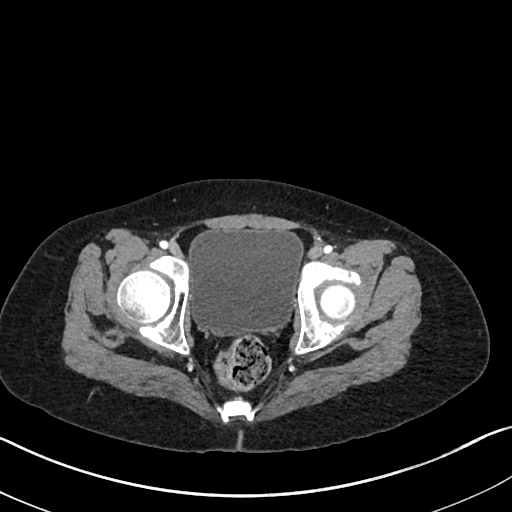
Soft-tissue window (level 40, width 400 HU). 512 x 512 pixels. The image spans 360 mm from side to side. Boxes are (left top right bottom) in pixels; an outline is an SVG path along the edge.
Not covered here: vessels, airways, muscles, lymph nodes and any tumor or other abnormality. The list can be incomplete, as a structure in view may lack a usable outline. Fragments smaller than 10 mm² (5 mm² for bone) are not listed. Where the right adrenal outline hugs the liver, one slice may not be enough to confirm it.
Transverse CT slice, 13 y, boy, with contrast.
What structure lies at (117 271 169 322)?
Right femoral head.
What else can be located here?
- Urinary bladder: outline M209 230H279L298 237L302 254L291 313L282 327L228 335L206 329L196 322L191 299L190 248L197 235Z
- Rectum: outline M247 334L256 336L265 344L271 355V369L266 377L251 389L246 391L226 389L216 379L213 362L221 349L226 350L233 340Z
- Left femoral head: (321 285 354 318)
- Other bones: outline M163 256H171L181 260L186 264L188 269L187 299L183 317V335L187 344L186 353H181L161 345L140 332V328L142 327H155L172 311L174 305L176 286L174 280L167 274L150 266L152 262Z; outline M239 400L249 405L250 410L253 412V417L251 419H248L243 414H237L230 415L227 421H225L222 418V414L218 409L222 410L227 402Z; outline M312 262H319L334 268L355 272L360 282L356 284L338 279H325L313 289V297L319 319L333 327L342 324L343 328L325 345L303 353H296L295 348L301 330L298 289L304 267Z
- Skin surface: outline M217 178L270 180L321 192L384 216L438 248L463 273L483 312L489 354L481 375L439 407L393 429L318 449L277 453L209 450L203 453H172L131 445L62 423L23 403L1 385V303L31 255L50 234L82 216L121 206L180 184Z